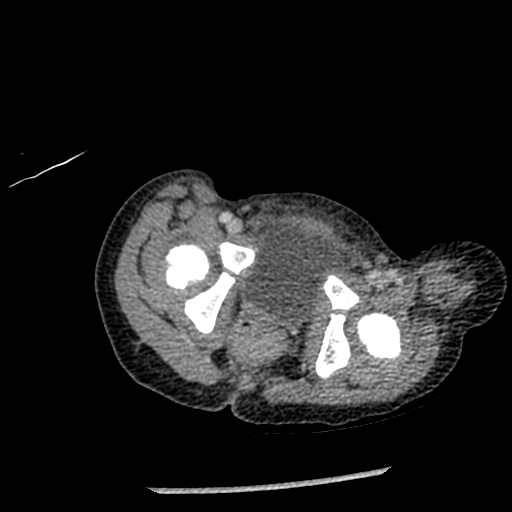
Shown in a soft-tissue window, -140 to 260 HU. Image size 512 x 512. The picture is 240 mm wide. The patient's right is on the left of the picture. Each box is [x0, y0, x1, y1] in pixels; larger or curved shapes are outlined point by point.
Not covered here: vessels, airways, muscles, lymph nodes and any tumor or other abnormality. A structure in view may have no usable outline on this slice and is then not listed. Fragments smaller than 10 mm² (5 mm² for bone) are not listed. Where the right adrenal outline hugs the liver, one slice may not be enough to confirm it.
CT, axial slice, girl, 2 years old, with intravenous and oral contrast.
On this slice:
Right proximal femur: [163, 243, 208, 290]
Rectum: outline 242,313 260,314 282,322 289,334 289,346 283,357 268,365 249,369 239,367 230,360 227,347 229,329 233,319
Urinary bladder: outline 280,226 318,236 335,250 332,264 318,280 307,316 294,327 240,298 265,233 270,228
Left proximal femur: [356, 310, 401, 360]
Other bones: outline 223,272 226,272 232,277 234,282 228,289 221,302 213,328 210,332 204,333 195,326 195,324 185,313 185,302 208,290 219,279; [220, 242, 254, 273]; [315, 314, 350, 377]; [324, 275, 358, 310]
Skin surface: outline 181,169 205,174 223,193 236,199 292,191 324,196 359,214 402,254 413,254 447,241 475,242 489,249 501,261 509,277 507,290 491,316 467,337 445,379 428,394 389,413 339,427 257,425 228,413 180,405 142,386 122,367 100,316 94,279 102,241 123,203 146,182